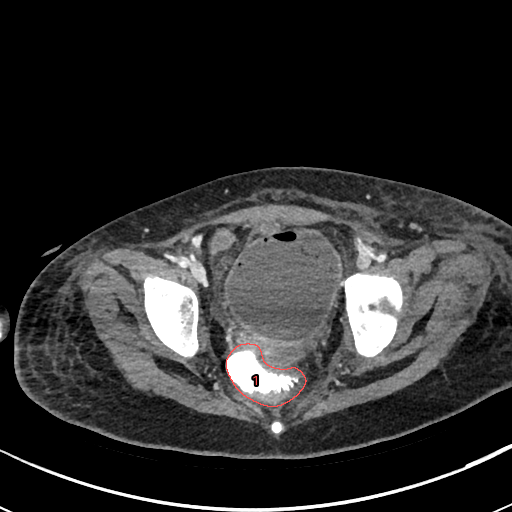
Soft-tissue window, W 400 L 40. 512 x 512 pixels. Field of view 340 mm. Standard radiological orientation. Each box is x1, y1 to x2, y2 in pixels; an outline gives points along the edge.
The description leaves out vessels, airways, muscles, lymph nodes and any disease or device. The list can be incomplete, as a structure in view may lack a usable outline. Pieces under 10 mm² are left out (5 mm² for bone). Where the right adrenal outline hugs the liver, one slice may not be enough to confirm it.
Transverse CT slice, 13 y, boy, with contrast.
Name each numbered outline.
1: rectum
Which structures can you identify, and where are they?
Rectum at outline [246, 343, 257, 345, 263, 360, 268, 365, 280, 369, 295, 367, 300, 370, 306, 381, 299, 393, 289, 401, 277, 406, 263, 405, 243, 395, 228, 375, 226, 359, 236, 346]; area 14.0 cm². Bone at outline [156, 276, 189, 288, 196, 297, 198, 346, 191, 356, 181, 355, 167, 346, 157, 336, 148, 319, 144, 304, 144, 282, 147, 277]; x1=271 y1=422 x2=281 y2=432; outline [355, 274, 392, 278, 401, 290, 399, 309, 396, 309, 386, 296, 381, 297, 377, 303, 371, 302, 367, 305, 370, 311, 387, 314, 396, 321, 392, 338, 373, 356, 366, 356, 358, 351, 346, 308, 344, 282]. Body surface (skin): outline [277, 166, 337, 169, 403, 182, 457, 198, 508, 222, 511, 225, 511, 388, 404, 437, 300, 461, 248, 461, 128, 445, 62, 421, 24, 392, 16, 376, 14, 344, 8, 324, 33, 278, 54, 253, 108, 222, 153, 202, 223, 176].